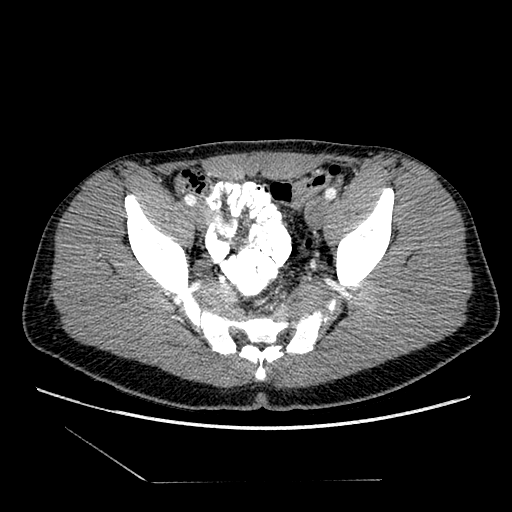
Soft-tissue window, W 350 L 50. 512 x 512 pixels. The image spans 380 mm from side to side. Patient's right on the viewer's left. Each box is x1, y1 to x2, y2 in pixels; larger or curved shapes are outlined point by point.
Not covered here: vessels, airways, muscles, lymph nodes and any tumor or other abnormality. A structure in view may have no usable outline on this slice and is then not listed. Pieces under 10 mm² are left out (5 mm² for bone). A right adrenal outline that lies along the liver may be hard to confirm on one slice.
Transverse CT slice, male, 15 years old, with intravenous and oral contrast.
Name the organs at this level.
Small intestine and large intestine.
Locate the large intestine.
Outline [186, 165, 199, 166, 206, 173, 211, 181, 211, 193, 201, 203, 189, 192, 179, 194, 177, 193, 172, 185, 172, 179, 177, 170]; outline [331, 163, 340, 163, 344, 165, 346, 172, 332, 185, 310, 197, 301, 208, 291, 209, 282, 205, 271, 196, 269, 192, 269, 183, 271, 180, 298, 180, 311, 171]; outline [306, 231, 312, 231, 317, 236, 318, 245, 316, 250, 312, 254, 307, 257, 302, 257, 298, 252, 298, 240, 300, 236].
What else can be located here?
Small intestine: outline [245, 180, 255, 180, 264, 185, 292, 240, 291, 251, 275, 279, 252, 298, 244, 297, 235, 288, 205, 246, 206, 198, 220, 181]
Skeleton: outline [130, 195, 135, 197, 148, 221, 168, 236, 174, 246, 183, 250, 187, 264, 185, 290, 199, 310, 235, 322, 262, 318, 275, 323, 282, 322, 285, 326, 273, 341, 253, 341, 243, 329, 230, 325, 227, 330, 235, 350, 232, 353, 221, 353, 212, 348, 203, 329, 187, 315, 184, 299, 160, 285, 136, 258, 130, 245, 125, 209, 126, 197]; outline [245, 346, 253, 346, 260, 351, 263, 351, 269, 346, 278, 346, 282, 354, 271, 361, 266, 359, 264, 359, 261, 362, 258, 360, 251, 361, 240, 355, 240, 352]; x1=256 y1=366 x2=265 y2=378; outline [316, 313, 318, 313, 320, 316, 319, 326, 317, 330, 317, 336, 311, 349, 304, 353, 288, 351, 287, 347, 295, 335, 298, 326]; outline [386, 188, 390, 188, 393, 192, 391, 232, 387, 247, 380, 260, 357, 285, 344, 285, 338, 279, 336, 270, 338, 245, 373, 211]
Outer skin contour: outline [231, 140, 319, 140, 361, 147, 379, 146, 407, 154, 433, 169, 459, 193, 473, 219, 499, 304, 493, 331, 473, 348, 402, 389, 360, 403, 310, 411, 182, 411, 117, 391, 34, 347, 22, 322, 24, 297, 42, 234, 63, 199, 95, 170, 122, 156]